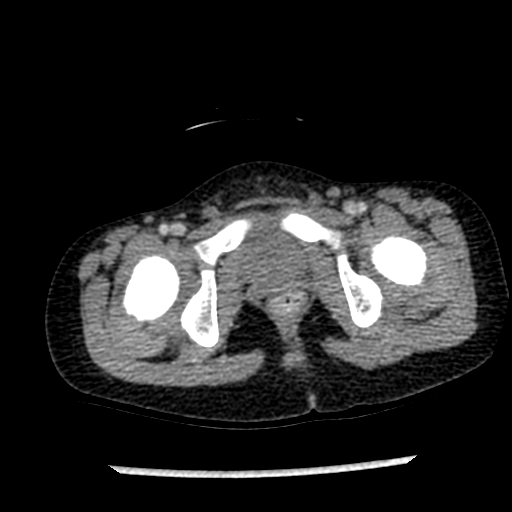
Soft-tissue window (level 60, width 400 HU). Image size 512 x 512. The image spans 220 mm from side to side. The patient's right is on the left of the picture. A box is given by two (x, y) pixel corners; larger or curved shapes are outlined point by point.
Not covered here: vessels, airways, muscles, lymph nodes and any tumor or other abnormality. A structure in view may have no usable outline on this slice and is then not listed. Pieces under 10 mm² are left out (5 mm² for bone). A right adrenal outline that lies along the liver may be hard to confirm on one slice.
Axial CT, boy, 4 years old, with intravenous and oral contrast.
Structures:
[{"structure": "right proximal femur", "location": ["outline (150, 254) (161, 256) (175, 265) (179, 276) (179, 290) (172, 306) (163, 316) (154, 321) (139, 321) (127, 315) (124, 296) (135, 265) (141, 258)"]},
{"structure": "urinary bladder", "location": ["outline (270, 230) (293, 238) (302, 249) (306, 262) (306, 272) (300, 280) (276, 291) (253, 287) (240, 274) (237, 258) (238, 251) (246, 237)"]},
{"structure": "rectum", "location": ["(266, 290)-(307, 320)"]},
{"structure": "left proximal femur", "location": ["(369, 234)-(426, 285)"]},
{"structure": "other bones", "location": ["(181, 270)-(218, 347)", "outline (238, 220) (245, 220) (248, 223) (248, 227) (238, 245) (229, 251) (221, 252) (217, 256) (213, 264) (209, 264) (202, 259) (195, 246) (213, 237) (228, 225)", "outline (291, 213) (304, 215) (322, 227) (331, 231) (339, 241) (337, 247) (334, 247) (334, 244) (332, 242) (329, 242) (325, 239) (318, 239) (316, 241) (305, 241) (285, 229) (282, 225) (282, 221)", "outline (342, 254) (346, 256) (350, 268) (356, 274) (364, 275) (376, 284) (382, 296) (380, 314) (377, 319) (367, 327) (357, 325) (352, 319) (339, 274) (338, 257)"]},
{"structure": "outer skin contour", "location": ["outline (253, 161) (282, 162) (345, 181) (430, 180) (451, 185) (470, 197) (492, 228) (510, 281) (510, 302) (485, 360) (457, 379) (396, 401) (260, 423) (216, 422) (159, 413) (93, 397) (68, 384) (53, 363) (45, 333) (48, 290) (68, 248) (83, 234) (100, 225) (169, 204) (215, 174)"]}]